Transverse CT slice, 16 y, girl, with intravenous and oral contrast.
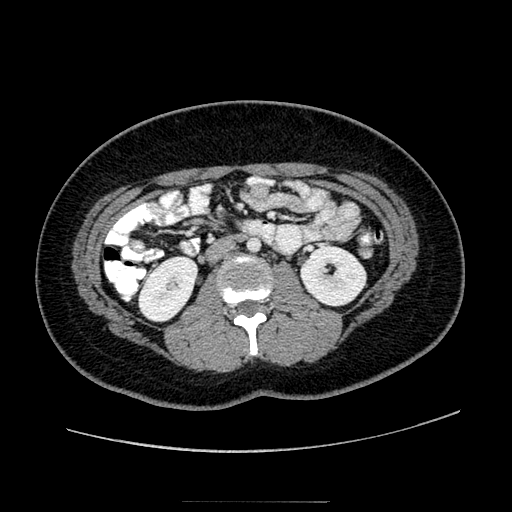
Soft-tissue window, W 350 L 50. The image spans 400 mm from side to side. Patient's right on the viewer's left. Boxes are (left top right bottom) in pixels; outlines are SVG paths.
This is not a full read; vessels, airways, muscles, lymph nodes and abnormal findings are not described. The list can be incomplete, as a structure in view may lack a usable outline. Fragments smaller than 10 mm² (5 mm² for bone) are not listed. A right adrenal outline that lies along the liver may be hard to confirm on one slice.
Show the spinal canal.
Outline M245 300H252L256 302L258 309L254 314L244 315L239 311V304Z.
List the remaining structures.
Large intestine: outline M106 245L116 249L124 259L135 262L145 269V274L139 282L135 294L129 299L123 298L118 294L115 286L104 271L102 263V250Z; outline M362 222L368 224L372 229H379L382 233L381 241L373 248L371 255L367 258L361 257L356 253L357 232Z; 12.7 cm²
Small intestine: outline M210 183H214L216 186L210 193L207 213L191 215L161 227L148 221L130 234V238L142 241L148 250H162L163 255L143 263L125 257L119 245L105 242V238L114 224L138 205L156 201L164 194L178 189L182 191L185 199L191 187Z; outline M194 237L199 238L200 245L197 255L191 256L182 252L179 248V245L183 239Z; (215 205 226 216); outline M253 175L278 181L302 180L326 190L339 204L354 202L359 207V215L353 231L342 240L322 239L305 243L288 256L273 250L255 235L243 241L236 240L234 223L238 220L260 218L278 224H297L310 222L316 214L314 211L300 212L287 206L256 210L238 195L245 185L244 181Z; 60.2 cm²
Right kidney: outline M172 257H187L194 261L197 266L195 282L186 302L172 317L164 321H153L145 317L141 312L139 294L154 269L163 261Z; 16.7 cm²
Left kidney: outline M324 246H334L345 250L360 263L365 271L366 280L361 290L351 301L342 305L333 306L322 303L307 290L301 278L300 269L304 262L314 250Z; 18.2 cm²
Bones: outline M260 289L268 293L263 298H260L258 300L246 298L234 304H231L226 301L224 297L227 290H231L237 294H250Z; outline M257 312L262 313L266 318L264 321L260 322L256 326L255 337L257 352L255 354H252L250 353L249 335L247 330L243 326L234 323V319L239 315H244L250 318Z
Skin surface: outline M229 100L291 102L342 114L392 140L425 170L455 219L465 265L461 305L451 327L431 350L378 381L339 395L320 399L263 396L211 411L171 409L112 391L82 375L62 355L46 329L36 294L38 243L58 192L89 154L123 130L173 110Z